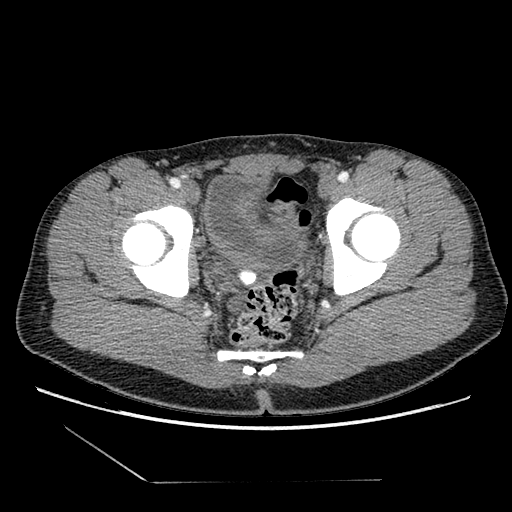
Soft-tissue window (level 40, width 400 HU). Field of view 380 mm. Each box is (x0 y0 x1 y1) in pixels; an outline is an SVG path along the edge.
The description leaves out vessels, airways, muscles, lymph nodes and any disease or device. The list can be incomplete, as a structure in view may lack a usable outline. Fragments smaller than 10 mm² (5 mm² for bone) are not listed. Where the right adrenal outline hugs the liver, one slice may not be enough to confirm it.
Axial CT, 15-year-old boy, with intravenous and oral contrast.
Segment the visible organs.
- Right femoral head: outline M139 224H148L154 227L163 238V248L159 256L155 260L145 264L132 261L127 256L123 247V239L126 232L133 226Z; 7.2 cm²
- Urinary bladder: outline M226 173L247 179L252 188L254 208L261 222L274 234L297 243L288 260L269 269H254L231 261L210 242L204 223L205 193L214 176Z; 29.8 cm²
- Large intestine: outline M290 270L299 273L300 310L291 322L289 341L276 349L231 347L226 341L227 332L239 314L249 288L272 274Z; outline M280 175H288L298 179L307 189L310 196L313 217L311 226L307 228L292 227L278 218L267 206V191L270 185Z; 34.0 cm²
- Small intestine: (241 271 256 283)
- Left femoral head: outline M372 214H379L390 218L394 222L399 233V240L395 250L389 256L380 260H371L361 255L354 246L352 240V232L356 224L363 218Z; 9.6 cm²
- Other bones: outline M165 206H176L186 211L191 217L193 226L187 258L188 288L181 297L148 288L140 281L132 268L135 264L145 265L156 260L161 261L173 247L174 240L163 226L152 220L139 223L135 219L136 215L141 212Z; outline M220 351L300 352L302 355L300 357L294 355H285L282 357H274L271 359L261 361L248 358H232L221 361L218 358V353Z; (243 366 255 375); (259 364 275 375); outline M344 198H351L377 208L375 213L367 211L352 220L343 235V243L354 253H358L368 260H382L385 269L381 276L369 285L350 293L341 294L334 286V262L326 223L329 211Z
- Skin surface: outline M260 134H301L344 142L383 144L425 158L454 174L477 204L493 260L507 293L503 318L495 338L447 372L407 393L352 411L295 419H228L155 407L97 387L26 348L16 328L18 299L40 220L50 202L67 184L95 166L123 154L173 148L212 138Z